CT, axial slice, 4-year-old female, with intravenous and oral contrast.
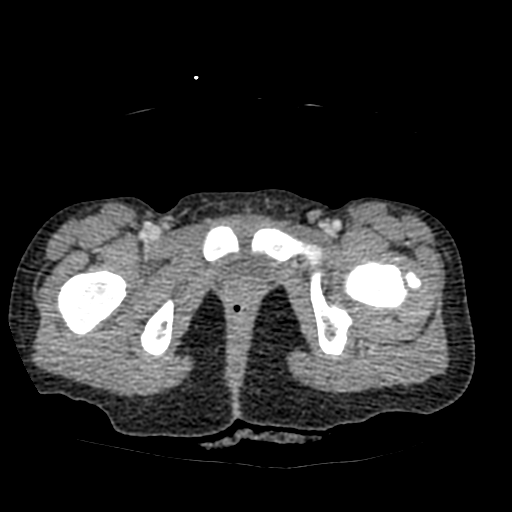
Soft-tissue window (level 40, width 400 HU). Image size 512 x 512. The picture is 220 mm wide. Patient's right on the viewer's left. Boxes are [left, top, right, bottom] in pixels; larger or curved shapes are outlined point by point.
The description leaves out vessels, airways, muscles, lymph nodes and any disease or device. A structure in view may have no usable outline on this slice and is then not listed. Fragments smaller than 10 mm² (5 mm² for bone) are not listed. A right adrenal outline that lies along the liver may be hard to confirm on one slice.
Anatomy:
[{"structure": "urinary bladder", "location": ["[219, 251, 274, 280]"]},
{"structure": "rectum", "location": ["[226, 293, 256, 350]"]},
{"structure": "right proximal femur", "location": ["outline 97,271 118,274 125,280 127,291 122,300 96,324 85,332 76,332 68,323 60,307 62,288 78,274"]},
{"structure": "left proximal femur", "location": ["[345, 263, 405, 307]", "[406, 271, 420, 288]"]},
{"structure": "other bones", "location": ["[141, 301, 173, 355]", "[203, 226, 238, 260]", "[252, 228, 304, 261]", "outline 316,273 320,274 319,286 327,305 330,307 335,306 344,310 351,319 351,323 346,332 346,342 341,353 337,355 327,354 319,345 317,323 310,295 312,277"]},
{"structure": "skin surface", "location": ["outline 266,189 284,190 327,204 362,198 394,200 427,212 443,225 461,260 474,338 473,370 466,387 455,400 434,411 386,413 303,439 250,437 213,445 179,437 128,435 117,429 96,408 50,393 34,381 12,331 10,295 26,248 53,215 73,204 104,198 132,198 152,206 166,207 198,193"]}]